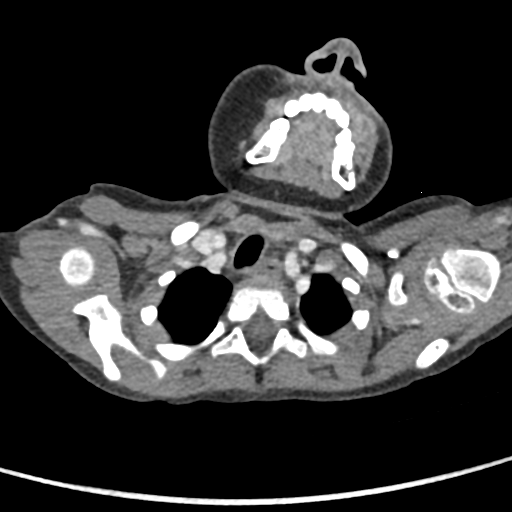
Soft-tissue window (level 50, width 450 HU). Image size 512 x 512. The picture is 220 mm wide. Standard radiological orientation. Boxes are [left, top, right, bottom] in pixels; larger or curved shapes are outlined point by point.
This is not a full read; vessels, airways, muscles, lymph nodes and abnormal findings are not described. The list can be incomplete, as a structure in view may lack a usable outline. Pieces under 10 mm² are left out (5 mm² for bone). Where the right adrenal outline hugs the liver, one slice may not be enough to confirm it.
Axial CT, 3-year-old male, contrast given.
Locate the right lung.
Outline 195,268 202,268 213,276 221,276 231,288 211,330 202,339 192,343 181,341 176,337 158,316 158,310 166,298 170,285 185,272.
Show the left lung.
Outline 320,274 328,276 339,287 341,295 345,299 350,312 346,321 326,333 315,331 302,312 302,299 310,291 312,279.
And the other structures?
- Spinal canal: [249, 321, 272, 344]
- Esophagus: [252, 259, 282, 279]
- Skeleton: outline 72,249 80,249 85,251 92,260 93,269 91,275 83,283 69,283 65,279 60,270 60,262 63,256; outline 97,295 105,295 108,302 118,312 121,332 139,353 138,355 116,343 110,346 110,357 120,373 118,379 110,379 104,373 102,359 89,339 89,319 85,315 76,313 73,310 77,304; [141, 305, 156, 325]; [153, 361, 163, 374]; [156, 344, 192, 360]; [160, 272, 173, 283]; [171, 222, 198, 245]; [201, 322, 224, 345]; outline 236,327 238,327 241,330 247,348 252,354 258,359 267,357 267,359 264,362 258,362 254,364 243,355 237,352 218,353 216,355 212,354 212,348 228,336; outline 245,288 277,291 287,305 287,318 282,320 274,319 259,303 247,319 230,319 228,317 228,313 234,301 234,297 238,291; outline 280,117 286,119 289,122 289,129 287,131 286,138 281,144 275,159 271,162 260,162 254,164 250,163 246,158 247,152 255,146 261,137 269,129 269,125 274,120; [272, 328, 306, 357]; outline 318,92 327,98 337,100 349,116 347,127 352,133 351,141 354,149 351,157 352,166 347,171 353,172 355,181 354,186 349,190 343,188 331,176 333,150 337,145 335,137 343,129 334,119 326,115 324,109 316,112 310,108 307,111 299,111 291,117 283,112 283,108 289,100 297,100 305,93 314,94; [299, 324, 336, 354]; [342, 243, 367, 275]; [342, 277, 359, 293]; [352, 310, 369, 329]; [389, 273, 407, 305]; [416, 338, 448, 367]; outline 459,249 487,252 499,264 499,275 491,295 486,301 482,301 470,294 473,307 464,313 450,308 439,297 438,291 433,292 429,289 430,283 426,274 428,267 437,268 447,277 448,283 453,288 455,286 442,263 442,258 445,252
- Outer skin contour: outline 336,43 351,49 357,84 384,120 391,137 392,161 379,198 381,206 433,195 476,202 510,197 510,332 440,373 374,397 345,401 172,404 126,399 97,387 1,307 1,230 20,226 65,200 103,184 170,199 205,192 213,181 208,152 210,120 231,80 242,71 258,65 299,67